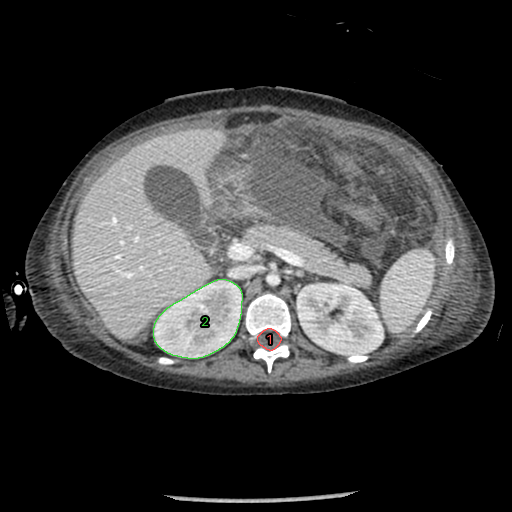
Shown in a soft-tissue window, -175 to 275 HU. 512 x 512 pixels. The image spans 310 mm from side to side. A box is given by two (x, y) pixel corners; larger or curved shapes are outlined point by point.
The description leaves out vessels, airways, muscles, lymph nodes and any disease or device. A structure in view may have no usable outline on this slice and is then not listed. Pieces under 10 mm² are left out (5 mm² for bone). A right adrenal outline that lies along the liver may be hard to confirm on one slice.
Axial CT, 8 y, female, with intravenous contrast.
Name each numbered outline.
1: spinal canal
2: right kidney
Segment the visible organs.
| Organ or tissue | Where |
|---|---|
| Spinal canal | (257, 328)-(281, 350) |
| Liver | outline (195, 129) (218, 130) (226, 135) (225, 142) (208, 162) (207, 183) (211, 199) (206, 201) (185, 170) (166, 162) (149, 166) (143, 174) (141, 186) (147, 203) (187, 237) (208, 266) (210, 275) (159, 308) (135, 336) (122, 339) (111, 332) (76, 280) (73, 265) (76, 216) (99, 176) (128, 151) (152, 138); about 66.0 cm² on this slice |
| Gallbladder | outline (159, 164) (167, 164) (182, 170) (193, 182) (209, 223) (219, 239) (216, 251) (212, 253) (201, 251) (184, 230) (161, 214) (147, 199) (144, 193) (144, 177) (152, 166); about 12.9 cm² on this slice |
| Spleen | outline (417, 248) (424, 248) (433, 255) (434, 274) (431, 288) (423, 306) (409, 325) (402, 331) (393, 333) (388, 329) (382, 313) (380, 286) (393, 264) (403, 255); about 12.0 cm² on this slice |
| Stomach | (210, 162)-(266, 217); about 7.4 cm² on this slice |
| Pancreas | outline (254, 224) (290, 227) (317, 240) (337, 253) (348, 266) (355, 263) (365, 267) (371, 273) (369, 287) (307, 270) (305, 269) (307, 261) (298, 253) (285, 247) (272, 243) (258, 245) (244, 243) (242, 237) (245, 231); about 11.0 cm² on this slice |
| Right kidney | outline (217, 279) (233, 282) (242, 293) (241, 314) (234, 336) (223, 347) (198, 358) (172, 355) (161, 349) (153, 337) (153, 327) (158, 316) (173, 303); about 18.7 cm² on this slice |
| Left kidney | outline (311, 283) (338, 283) (361, 291) (371, 302) (383, 327) (381, 343) (365, 354) (340, 355) (313, 342) (302, 329) (296, 309) (299, 292); about 18.4 cm² on this slice |
| Skeleton | (159, 358)-(172, 363); (246, 294)-(290, 336); outline (281, 345) (287, 346) (289, 354) (286, 357) (278, 356) (272, 362) (271, 370) (269, 372) (266, 361) (262, 358) (256, 359) (253, 356) (255, 351) (259, 348) (262, 348) (266, 351) (271, 351); (348, 355)-(367, 362); (415, 310)-(431, 331); (445, 240)-(453, 263) |
| Outer skin contour | outline (256, 86) (281, 86) (326, 94) (369, 110) (409, 133) (442, 167) (483, 237) (493, 270) (491, 314) (485, 327) (471, 342) (405, 371) (344, 389) (277, 395) (214, 395) (147, 385) (88, 363) (68, 351) (24, 300) (13, 299) (28, 246) (39, 221) (69, 174) (102, 138) (131, 117) (174, 96) |